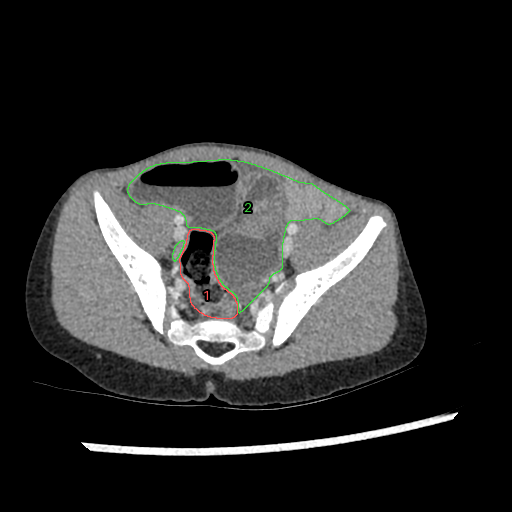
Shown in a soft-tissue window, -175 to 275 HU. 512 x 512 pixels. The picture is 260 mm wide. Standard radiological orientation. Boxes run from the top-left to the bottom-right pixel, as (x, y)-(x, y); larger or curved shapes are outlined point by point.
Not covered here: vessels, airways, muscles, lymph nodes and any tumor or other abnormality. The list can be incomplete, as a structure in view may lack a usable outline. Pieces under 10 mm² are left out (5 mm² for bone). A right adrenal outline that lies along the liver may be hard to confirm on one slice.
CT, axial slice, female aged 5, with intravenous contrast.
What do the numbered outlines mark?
1: large bowel
2: small bowel
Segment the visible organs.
Small bowel: outline (218, 159) (248, 162) (299, 182) (312, 183) (350, 210) (330, 224) (317, 218) (291, 220) (283, 237) (282, 268) (239, 313) (236, 296) (222, 284) (215, 270) (215, 233) (209, 229) (188, 227) (179, 211) (154, 203) (139, 204) (127, 192) (129, 183) (155, 164); (172, 240)-(184, 261); area 39.2 cm²
Large bowel: outline (191, 229) (206, 230) (214, 236) (213, 270) (220, 284) (233, 295) (237, 303) (237, 314) (232, 318) (216, 318) (204, 315) (194, 308) (190, 302) (188, 284) (180, 274) (179, 258) (184, 249) (187, 234); area 8.0 cm²
Bone: outline (95, 192) (98, 192) (132, 241) (151, 255) (159, 265) (160, 277) (165, 288) (162, 333) (153, 326) (130, 279) (104, 239) (94, 205); outline (269, 303) (273, 305) (269, 326) (266, 331) (258, 332) (264, 338) (263, 345) (257, 349) (241, 351) (221, 364) (212, 364) (205, 361) (190, 345) (174, 343) (168, 336) (170, 325) (175, 320) (181, 320) (188, 329) (202, 322) (212, 320) (226, 321) (233, 324) (241, 334) (247, 335) (257, 331) (256, 319) (258, 312) with a hole (198, 340) (232, 341) (235, 347) (218, 357) (214, 357) (205, 353) (197, 345); (171, 307)-(177, 317); outline (373, 216) (380, 216) (386, 224) (366, 254) (349, 272) (318, 298) (280, 344) (274, 345) (272, 340) (278, 320) (278, 310) (284, 298) (296, 286) (296, 277) (303, 272) (322, 266) (336, 257) (354, 241)
Body surface (skin): outline (197, 143) (262, 149) (286, 158) (333, 184) (384, 204) (399, 227) (424, 307) (425, 337) (415, 358) (368, 385) (312, 403) (233, 406) (211, 400) (151, 403) (129, 399) (99, 387) (46, 350) (30, 327) (25, 293) (34, 248) (57, 201) (76, 179) (87, 172) (148, 160) (174, 148)